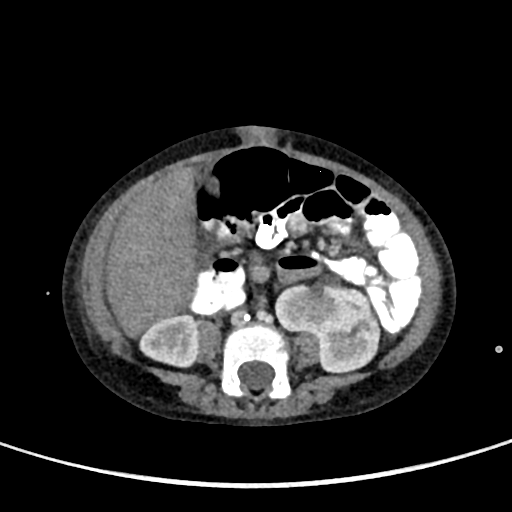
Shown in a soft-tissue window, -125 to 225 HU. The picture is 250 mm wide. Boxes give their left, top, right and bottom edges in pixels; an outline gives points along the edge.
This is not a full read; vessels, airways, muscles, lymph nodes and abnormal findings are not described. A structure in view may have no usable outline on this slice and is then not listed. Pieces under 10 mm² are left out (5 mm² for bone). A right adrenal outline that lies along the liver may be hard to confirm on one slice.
Axial CT, male, 2 years old, with contrast.
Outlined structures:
- Liver: outline (187, 166) (195, 169) (191, 233) (194, 278) (187, 304) (181, 312) (153, 322) (132, 337) (121, 326) (108, 297) (106, 269) (112, 236) (122, 215) (144, 190)
- Gallbladder: left=208, top=180, right=217, bottom=191
- Small bowel: outline (338, 172) (359, 179) (379, 195) (396, 213) (417, 249) (422, 269) (420, 296) (412, 318) (396, 333) (389, 334) (383, 329) (369, 296) (362, 289) (339, 277) (310, 254) (312, 250) (332, 258) (357, 254) (378, 267) (362, 231) (363, 221) (360, 218) (355, 221) (349, 239) (337, 235) (305, 236) (283, 241) (271, 250) (262, 249) (255, 243) (260, 214) (272, 211) (294, 195) (307, 196) (330, 186)
- Large bowel: outline (224, 258) (234, 258) (244, 268) (247, 275) (246, 302) (234, 311) (223, 315) (211, 317) (194, 315) (189, 310) (189, 304) (194, 290) (196, 273) (212, 260); outline (248, 145) (273, 146) (323, 166) (333, 172) (333, 181) (308, 194) (294, 194) (273, 209) (258, 213) (255, 232) (247, 243) (220, 247) (215, 237) (196, 218) (195, 192) (204, 186) (216, 194) (220, 183) (207, 174) (208, 167) (225, 153); left=251, top=265, right=269, bottom=283; outline (287, 254) (305, 254) (318, 260) (323, 267) (321, 273) (314, 277) (300, 279) (289, 284) (282, 283) (277, 276) (276, 259) (280, 256)
- Right kidney: outline (182, 315) (192, 316) (195, 321) (197, 351) (195, 360) (191, 365) (186, 367) (172, 365) (154, 359) (142, 351) (140, 347) (141, 337) (151, 326) (160, 320)
- Left kidney: outline (297, 285) (307, 287) (312, 294) (319, 294) (326, 286) (346, 287) (367, 299) (379, 331) (375, 353) (368, 362) (346, 371) (327, 371) (320, 363) (318, 336) (311, 331) (290, 330) (282, 326) (275, 311) (276, 301) (284, 290)
- Bone: outline (256, 326) (267, 328) (280, 338) (282, 343) (276, 350) (286, 354) (285, 375) (289, 393) (285, 397) (272, 397) (270, 395) (273, 390) (272, 382) (275, 377) (275, 370) (267, 361) (256, 358) (242, 362) (237, 368) (240, 395) (228, 394) (222, 387) (225, 350) (229, 337) (238, 330)
- Body surface (skin): outline (234, 126) (292, 130) (346, 148) (398, 182) (423, 207) (441, 233) (455, 274) (455, 312) (451, 328) (427, 372) (412, 387) (384, 405) (350, 417) (277, 429) (236, 429) (179, 421) (156, 415) (122, 399) (103, 385) (80, 358) (62, 310) (64, 263) (80, 223) (117, 180) (147, 158) (191, 136)